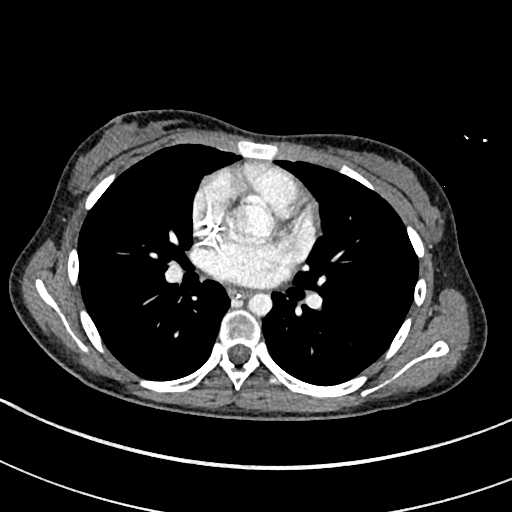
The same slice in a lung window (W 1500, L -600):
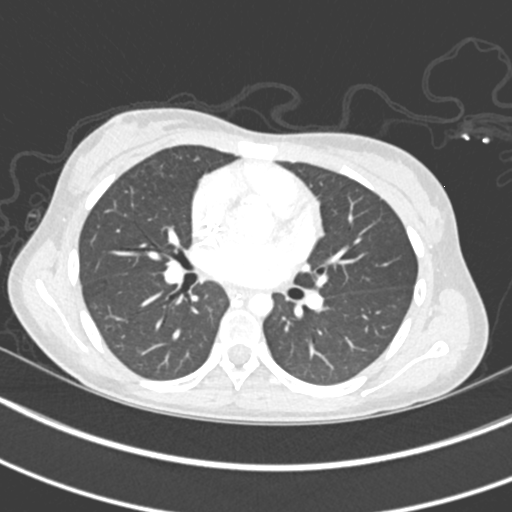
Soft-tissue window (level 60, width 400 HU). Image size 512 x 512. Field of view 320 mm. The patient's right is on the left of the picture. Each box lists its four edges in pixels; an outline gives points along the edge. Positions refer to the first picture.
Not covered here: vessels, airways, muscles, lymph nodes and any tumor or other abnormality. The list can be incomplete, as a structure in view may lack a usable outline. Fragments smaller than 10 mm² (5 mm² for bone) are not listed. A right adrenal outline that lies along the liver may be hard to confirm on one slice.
CT, axial slice, 16 y, female, contrast given.
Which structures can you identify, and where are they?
Right breast: outline (156, 118) (185, 118) (191, 120) (193, 124) (187, 129) (162, 135) (122, 151) (106, 162) (77, 193) (70, 193) (68, 178) (74, 162) (110, 126) (122, 119)
Right lung: outline (181, 144) (199, 144) (236, 157) (234, 161) (205, 173) (199, 180) (191, 201) (191, 243) (183, 250) (197, 281) (200, 284) (207, 280) (216, 282) (225, 291) (229, 306) (219, 321) (207, 358) (194, 371) (174, 379) (148, 379) (129, 369) (108, 348) (90, 315) (79, 278) (78, 239) (88, 213) (121, 174) (155, 152) with a hole (170, 227) (180, 241) (178, 247) (167, 239) with a hole (149, 251) (155, 251) (160, 257) (152, 259) (147, 254) with a hole (170, 258) (187, 270) (179, 287) (168, 284) (163, 278) (167, 268) (165, 264) with a hole (157, 293) (159, 295) (154, 300) (144, 306) (141, 304)
Heart: outline (245, 161) (267, 162) (284, 169) (304, 186) (317, 208) (319, 231) (315, 241) (293, 277) (275, 288) (248, 288) (217, 281) (203, 274) (189, 254) (193, 245) (193, 201) (201, 182) (212, 172)
Esophagus: left=228, top=288, right=252, bottom=302
Spinal canal: left=229, top=345, right=249, bottom=364
Left lung: outline (281, 162) (306, 162) (320, 166) (374, 192) (399, 217) (417, 258) (417, 279) (411, 303) (385, 350) (354, 376) (331, 385) (309, 383) (283, 369) (273, 359) (262, 330) (262, 323) (274, 305) (272, 295) (279, 292) (289, 299) (286, 292) (294, 286) (298, 273) (310, 270) (308, 257) (324, 234) (320, 203) with a hole (341, 249) (345, 251) (339, 260) (329, 263) (328, 260) with a hole (323, 273) (327, 279) (318, 287) (315, 281) with a hole (303, 288) (316, 289) (324, 301) (319, 312) (304, 306) (299, 318) (293, 308) (303, 296)
Left breast: outline (328, 144) (376, 150) (411, 165) (422, 176) (441, 209) (446, 224) (446, 233) (442, 241) (437, 245) (432, 242) (415, 207) (398, 187) (367, 169) (329, 152) (326, 149)
Skeleton: outline (37, 279) (39, 279) (42, 282) (46, 291) (55, 302) (59, 312) (64, 317) (72, 333) (87, 348) (86, 351) (84, 351) (78, 345) (72, 335) (67, 330) (59, 313) (53, 307) (46, 303) (41, 297) (35, 285); left=67, top=250, right=78, bottom=284; outline (83, 311) (88, 315) (95, 326) (100, 339) (102, 351) (98, 350) (94, 346) (82, 325) (80, 315); outline (112, 175) (112, 181) (95, 202) (89, 208) (87, 208) (85, 204) (88, 196) (101, 181); outline (238, 310) (253, 317) (259, 327) (257, 343) (262, 342) (271, 359) (294, 378) (315, 386) (334, 386) (362, 376) (365, 378) (364, 382) (355, 390) (341, 396) (318, 397) (294, 392) (282, 383) (257, 355) (258, 365) (248, 374) (239, 389) (235, 388) (219, 362) (195, 385) (185, 391) (158, 392) (141, 384) (143, 381) (177, 380) (198, 370) (209, 359) (215, 344) (222, 343) (220, 332) (225, 316) with a hole (239, 313) (245, 315) (254, 325) (250, 339) (237, 337) (232, 340) (227, 335) (229, 328) (226, 322) with a hole (236, 343) (242, 343) (252, 350) (249, 360) (243, 366) (244, 372) (231, 370) (233, 364) (226, 353) (226, 350); left=238, top=142, right=276, bottom=159; outline (343, 166) (359, 174) (369, 182) (373, 188) (370, 188) (355, 178) (343, 173) (341, 171); outline (440, 340) (444, 342) (448, 347) (448, 351) (445, 354) (437, 357) (428, 357) (417, 361) (398, 375) (390, 383) (375, 389) (363, 396) (361, 394) (363, 391) (374, 388) (385, 380) (392, 377) (409, 362) (426, 353) (437, 341); outline (408, 319) (410, 321) (410, 327) (405, 339) (398, 349) (387, 358) (387, 353) (390, 349) (390, 346) (394, 338) (404, 322); outline (408, 227) (413, 229) (421, 240) (424, 249) (423, 255) (421, 256) (419, 256) (416, 253) (412, 245) (408, 235); left=414, top=279, right=426, bottom=305
Outer skin contour: outline (162, 108) (198, 112) (261, 134) (361, 136) (388, 144) (416, 160) (435, 179) (447, 198) (461, 256) (485, 313) (487, 338) (475, 366) (448, 391) (399, 409) (325, 423) (252, 423) (185, 417) (124, 403) (95, 391) (57, 363) (28, 332) (14, 309) (8, 287) (14, 263) (44, 219) (62, 172) (76, 149) (117, 116) (136, 110)